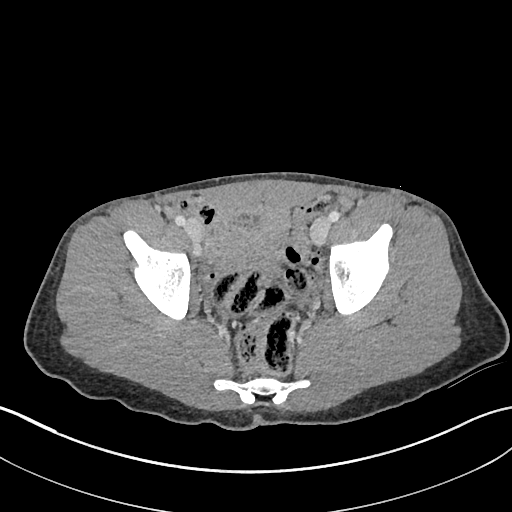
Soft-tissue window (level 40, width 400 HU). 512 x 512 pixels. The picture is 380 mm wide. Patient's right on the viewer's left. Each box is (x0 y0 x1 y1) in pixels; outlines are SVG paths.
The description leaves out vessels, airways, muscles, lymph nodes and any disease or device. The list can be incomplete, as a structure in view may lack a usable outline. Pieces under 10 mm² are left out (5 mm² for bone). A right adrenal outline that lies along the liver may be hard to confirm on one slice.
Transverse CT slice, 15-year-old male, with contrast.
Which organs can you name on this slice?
Small intestine, large intestine and rectum.
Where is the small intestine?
Outline M264 205L290 210L288 230L276 252L277 275L273 276L255 264L211 268L204 251V237L214 223L218 209H251Z; 25.4 cm².
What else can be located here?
- Large intestine: outline M190 195L197 196L214 206L216 210V215L213 222L209 226L203 224L194 215L181 213L172 207V202L175 199Z; outline M324 194L331 195V207L307 228L311 245L323 254V264L308 307L305 310L283 308L261 316L234 320L216 315L205 283L206 275L253 266L271 278H278L281 273L279 251L290 232L293 208Z; 43.1 cm²
- Rectum: outline M280 310H294L297 314L290 372L282 378L244 373L238 362L236 350L235 332L238 324L262 318Z; 19.3 cm²
- Bones: outline M128 230L135 232L151 248L185 254L190 267V283L187 311L181 319H174L159 310L138 285L134 276V270L138 264L123 237Z; outline M260 378L274 379L284 384H292L306 380L309 382V385L306 387H298L293 389L287 394L286 398L278 404L273 401V398L276 395L274 391L267 394L252 391L251 394L254 397V401L252 403H246L241 399L240 395L236 391L232 389L219 390L214 386V383L217 380H228L237 384H245L247 382Z; outline M385 223L392 229L387 252L388 271L375 295L363 307L350 314H342L336 307L331 289L329 271L331 249L335 245L365 241Z
- Skin surface: outline M264 172L318 174L395 188L437 206L451 220L477 278L509 326L510 344L506 351L495 361L455 383L359 421L309 426L280 423L243 430L225 429L210 423H176L135 411L110 399L87 397L36 365L24 343L26 321L62 236L78 218L119 198L211 178Z